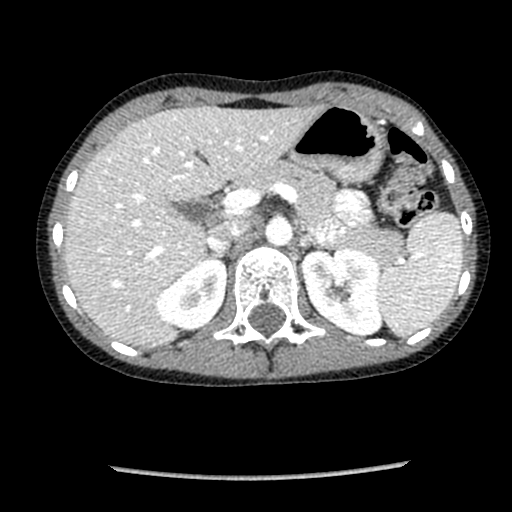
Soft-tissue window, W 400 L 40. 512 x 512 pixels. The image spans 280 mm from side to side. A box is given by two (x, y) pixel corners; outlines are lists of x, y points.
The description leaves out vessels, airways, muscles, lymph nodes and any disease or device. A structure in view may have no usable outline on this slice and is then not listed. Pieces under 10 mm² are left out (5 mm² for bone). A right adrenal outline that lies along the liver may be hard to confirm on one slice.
Transverse CT slice, male, 12 years old, with intravenous and oral contrast.
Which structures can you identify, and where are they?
Spinal canal at (249, 304)-(285, 332). Liver: outline (308, 104) (323, 106) (281, 155) (233, 178) (215, 191) (183, 197) (169, 204) (178, 217) (203, 228) (207, 246) (207, 255) (174, 278) (155, 298) (155, 314) (173, 328) (177, 336) (162, 347) (141, 348) (123, 343) (103, 331) (78, 302) (68, 276) (64, 251) (72, 196) (83, 172) (99, 151) (135, 122) (164, 110) (190, 106) (268, 110); 91.4 cm². Gallbladder at (173, 199)-(214, 222); 2.3 cm². Spleen: outline (433, 212) (452, 214) (459, 222) (462, 236) (459, 277) (450, 299) (438, 316) (419, 331) (400, 336) (388, 326) (380, 311) (380, 278) (387, 268) (402, 266) (408, 260) (406, 242) (410, 231) (422, 217); 21.2 cm². Stomach at outline (331, 106) (347, 107) (365, 115) (381, 132) (384, 144) (381, 163) (364, 181) (341, 181) (326, 171) (300, 165) (288, 155) (306, 127); 15.5 cm². The pancreas is at outline (281, 161) (322, 174) (334, 182) (335, 189) (330, 215) (313, 228) (309, 229) (300, 222) (295, 209) (298, 196) (289, 184) (275, 182) (265, 189) (232, 187) (232, 184) (239, 178); outline (352, 228) (377, 228) (396, 232) (400, 234) (404, 240) (403, 252) (394, 262) (383, 268) (372, 255) (356, 247) (345, 246) (330, 248) (325, 246) (325, 244) (331, 242) (342, 233); 14.5 cm². The small intestine is at outline (341, 188) (352, 188) (362, 191) (369, 199) (369, 206) (376, 218) (376, 223) (372, 226) (347, 227) (326, 243) (317, 245) (309, 238) (308, 231) (314, 230) (332, 217) (334, 199); 5.9 cm². The large intestine is at outline (392, 123) (415, 138) (434, 164) (426, 181) (417, 187) (432, 191) (437, 196) (438, 206) (422, 213) (405, 227) (400, 226) (380, 205) (380, 196) (391, 179) (394, 169) (386, 141) (387, 127); 11.3 cm². Right adrenal gland: (213, 252)-(226, 257). Right kidney at outline (211, 260) (220, 261) (226, 270) (223, 298) (213, 316) (203, 325) (191, 329) (182, 329) (164, 320) (156, 308) (156, 302) (161, 293) (194, 267); 10.1 cm². Left kidney: outline (345, 248) (366, 253) (379, 268) (375, 300) (382, 325) (369, 335) (350, 333) (324, 317) (312, 303) (304, 282) (302, 262) (307, 255) (325, 251) (332, 257) (335, 251); 16.0 cm². The bones are at (52, 223)-(62, 246); (62, 285)-(76, 308); (66, 171)-(77, 191); (111, 341)-(136, 355); outline (261, 247) (277, 250) (291, 262) (298, 287) (298, 311) (309, 324) (322, 328) (322, 335) (310, 336) (301, 343) (291, 342) (286, 337) (277, 337) (270, 347) (259, 339) (234, 343) (228, 338) (214, 337) (216, 332) (232, 323) (236, 314) (234, 288) (239, 261) (248, 252) with a hole (270, 300) (282, 308) (286, 320) (274, 334) (266, 338) (248, 323) (247, 316) (254, 305); (366, 339)-(385, 346); (408, 327)-(430, 344); (412, 122)-(423, 135); (442, 160)-(454, 182); (458, 271)-(470, 294); (461, 212)-(471, 233). Skin surface at outline (324, 70) (362, 74) (410, 97) (457, 150) (475, 181) (489, 223) (489, 261) (477, 302) (456, 335) (426, 360) (401, 371) (345, 381) (281, 385) (200, 387) (157, 383) (118, 373) (84, 354) (56, 319) (42, 289) (36, 260) (36, 227) (48, 181) (88, 121) (122, 91) (163, 74) (193, 72) (271, 80).